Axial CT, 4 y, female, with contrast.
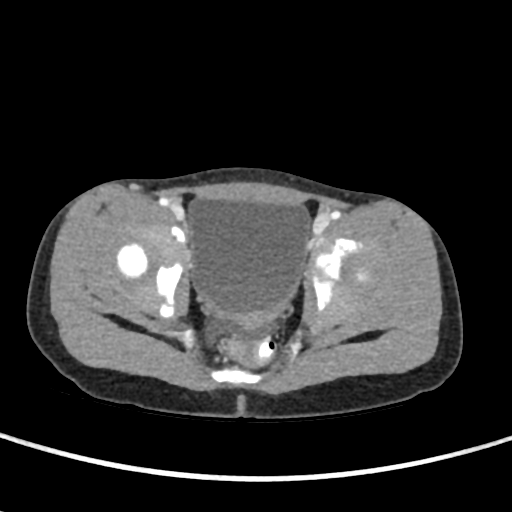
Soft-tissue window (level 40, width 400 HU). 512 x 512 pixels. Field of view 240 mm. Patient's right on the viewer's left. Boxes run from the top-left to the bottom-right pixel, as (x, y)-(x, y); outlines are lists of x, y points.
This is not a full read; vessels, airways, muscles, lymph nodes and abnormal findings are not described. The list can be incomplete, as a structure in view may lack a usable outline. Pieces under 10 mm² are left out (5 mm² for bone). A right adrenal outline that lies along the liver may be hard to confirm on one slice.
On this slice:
The bladder is at outline (201, 197) (279, 200) (297, 204) (307, 212) (308, 234) (301, 276) (287, 300) (263, 313) (231, 315) (220, 311) (203, 297) (193, 278) (189, 225) (190, 203). The rectum is at outline (266, 339) (275, 341) (277, 344) (277, 350) (272, 359) (264, 367) (258, 369) (252, 369) (242, 363) (235, 361) (229, 355) (227, 350) (227, 344) (229, 340) (252, 341). Uterus with cervix at (236, 314)-(275, 327). Upper right femur at outline (127, 244) (136, 244) (140, 246) (145, 255) (146, 269) (143, 273) (136, 277) (130, 277) (125, 275) (119, 269) (117, 264) (118, 252) (123, 246). Upper left femur at (357, 268)-(372, 281). The remaining bones are at outline (175, 264) (179, 264) (181, 267) (181, 272) (173, 291) (173, 303) (170, 305) (173, 308) (173, 312) (171, 315) (166, 317) (160, 313) (160, 309) (162, 305) (164, 304) (169, 306) (170, 304) (168, 303) (166, 297) (160, 294) (158, 291) (157, 275) (161, 267) (170, 268); (172, 227)-(184, 241); outline (224, 370) (237, 370) (244, 372) (246, 374) (259, 376) (259, 379) (255, 382) (249, 383) (245, 381) (218, 381) (213, 377) (212, 374) (214, 372); (259, 341)-(272, 357); (314, 278)-(331, 309); outline (340, 238) (352, 240) (355, 243) (356, 247) (351, 251) (344, 251) (344, 254) (340, 257) (338, 276) (337, 278) (333, 278) (326, 274) (324, 270) (317, 265) (317, 259) (322, 254) (330, 254) (333, 250) (333, 247) (336, 244) (336, 240). The body surface (skin) is at outline (228, 167) (278, 170) (341, 188) (379, 194) (401, 202) (420, 215) (433, 228) (447, 251) (459, 294) (462, 347) (448, 378) (430, 391) (388, 409) (329, 419) (262, 422) (186, 419) (109, 405) (90, 397) (64, 377) (34, 342) (26, 314) (34, 259) (53, 218) (75, 197) (105, 182) (165, 178).